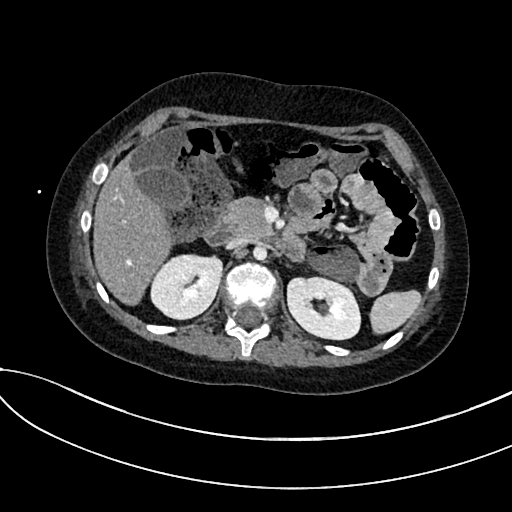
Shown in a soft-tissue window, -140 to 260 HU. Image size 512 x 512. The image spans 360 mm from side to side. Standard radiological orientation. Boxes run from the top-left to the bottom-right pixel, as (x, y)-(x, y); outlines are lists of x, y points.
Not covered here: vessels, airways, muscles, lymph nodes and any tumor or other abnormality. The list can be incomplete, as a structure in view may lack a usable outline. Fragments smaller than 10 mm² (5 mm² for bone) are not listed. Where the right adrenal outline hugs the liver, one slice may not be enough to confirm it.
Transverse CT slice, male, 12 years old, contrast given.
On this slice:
Vertebral canal at (235, 306)-(261, 326). Liver at outline (129, 153) (128, 167) (135, 187) (158, 206) (172, 238) (169, 253) (149, 281) (140, 302) (133, 306) (119, 300) (107, 288) (98, 273) (93, 251) (94, 218) (100, 192) (108, 176). Gallbladder at outline (174, 126) (182, 128) (182, 135) (171, 167) (183, 176) (190, 193) (188, 202) (181, 208) (167, 207) (145, 196) (138, 188) (130, 169) (130, 157) (140, 146) (162, 130). Spleen: (370, 290)-(421, 335). Pancreas: (227, 197)-(272, 238). The duodenum is at outline (224, 211) (225, 218) (227, 221) (233, 224) (233, 234) (231, 238) (222, 245) (209, 245) (204, 240) (203, 235) (218, 222) (221, 214); (274, 235)-(305, 263). The small bowel is at outline (265, 138) (274, 142) (277, 146) (274, 153) (275, 161) (270, 165) (272, 170) (272, 180) (270, 182) (260, 183) (252, 178) (250, 174) (250, 165) (255, 159) (260, 157) (265, 152) (266, 147) (263, 141) (263, 139); outline (318, 167) (328, 169) (338, 180) (333, 191) (336, 209) (330, 226) (324, 230) (310, 233) (281, 234) (288, 223) (285, 215) (288, 210) (289, 191) (294, 185) (308, 181) (312, 176) (312, 171); outline (374, 156) (384, 160) (416, 194) (415, 213) (421, 231) (411, 259) (396, 261) (381, 292) (367, 297) (358, 286) (361, 263) (365, 259) (347, 234) (366, 230) (374, 215) (356, 209) (352, 199) (339, 190) (346, 176) (358, 171) (361, 160). Large bowel at outline (188, 127) (218, 127) (233, 138) (231, 152) (216, 159) (233, 190) (233, 196) (219, 213) (216, 222) (199, 237) (175, 244) (161, 207) (181, 210) (191, 200) (191, 188) (187, 178) (172, 165); outline (235, 153) (241, 159) (247, 172) (247, 177) (243, 177) (236, 172) (231, 160) (232, 155); outline (303, 141) (317, 142) (325, 148) (333, 141) (363, 144) (370, 154) (359, 160) (355, 171) (346, 173) (341, 179) (326, 163) (321, 162) (311, 170) (308, 178) (298, 179) (289, 187) (277, 186) (274, 183) (272, 168) (276, 163) (276, 153) (280, 149) (295, 150); (307, 244)-(359, 284). Right kidney at outline (186, 253) (200, 257) (216, 257) (222, 262) (222, 270) (217, 291) (209, 306) (188, 319) (175, 319) (164, 314) (154, 305) (151, 298) (151, 285) (157, 272) (168, 260). The left kidney is at outline (296, 277) (320, 277) (345, 285) (354, 295) (359, 307) (360, 327) (357, 333) (343, 340) (328, 340) (313, 335) (301, 327) (287, 304) (288, 283). Bone: (81, 212)-(90, 231); (92, 164)-(107, 183); (96, 283)-(108, 301); (147, 325)-(174, 334); outline (230, 318) (248, 334) (253, 330) (260, 328) (264, 324) (268, 326) (269, 329) (267, 334) (254, 342) (248, 355) (242, 354) (241, 342) (235, 336) (230, 335) (227, 332) (226, 325); (227, 263)-(275, 306); (326, 346)-(347, 355); (384, 332)-(401, 348); (428, 268)-(438, 287); (429, 210)-(439, 229). Body surface (skin): outline (200, 72) (228, 72) (280, 84) (319, 84) (361, 90) (392, 104) (415, 127) (457, 199) (469, 248) (469, 281) (461, 320) (451, 341) (431, 362) (391, 383) (339, 397) (287, 393) (253, 385) (209, 385) (163, 377) (121, 361) (92, 343) (71, 322) (52, 288) (46, 259) (50, 208) (64, 170) (91, 135) (136, 99) (164, 82).